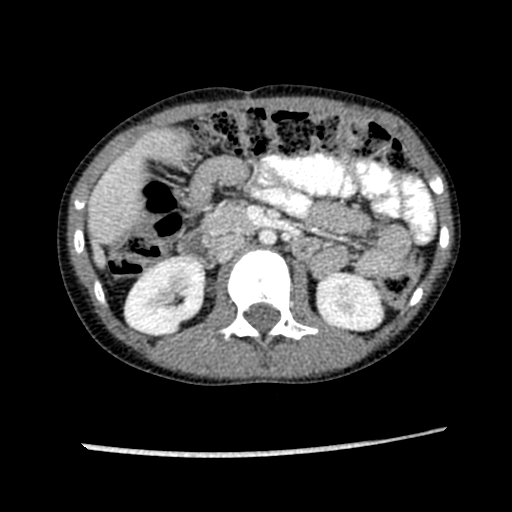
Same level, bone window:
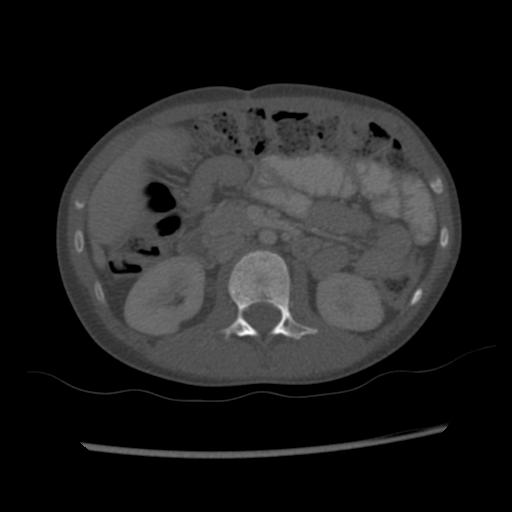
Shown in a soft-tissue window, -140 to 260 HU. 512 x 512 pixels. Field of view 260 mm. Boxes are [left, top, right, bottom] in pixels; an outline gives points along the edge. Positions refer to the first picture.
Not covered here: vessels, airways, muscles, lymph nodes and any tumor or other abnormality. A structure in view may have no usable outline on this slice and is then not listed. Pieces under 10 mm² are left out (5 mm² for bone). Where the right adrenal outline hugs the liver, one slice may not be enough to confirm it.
Pediatric CT, axial slice, 10 y, female, IV and oral contrast given.
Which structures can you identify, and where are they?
Spinal canal: [246, 303, 278, 329]
Liver: outline 161,127 175,127 185,133 189,142 187,160 182,167 173,167 152,159 145,161 146,177 140,186 141,216 111,243 100,244 104,252 104,264 98,267 93,260 87,226 90,196 106,170 120,155 141,136
Pancreas: [203, 203, 253, 236]
Duodenum: outline 198,228 201,232 201,237 204,244 214,258 215,263 211,267 206,267 198,258 192,255 181,254 177,249 177,246 183,235 187,232
Small intestine: outline 335,150 348,150 417,176 431,194 437,222 434,237 422,245 412,242 404,261 386,273 365,276 358,273 350,261 342,269 314,277 291,249 297,238 310,236 342,244 359,253 375,239 374,229 370,229 367,235 328,231 265,205 242,190 219,183 213,187 211,205 207,209 196,209 188,201 192,174 203,160 211,156 242,159 286,157
Large intestine: outline 153,179 165,182 179,196 185,210 183,233 165,257 148,266 139,275 112,278 106,269 108,250 141,220 144,211 142,186; outline 237,106 335,113 374,120 402,141 421,173 404,171 349,148 250,156 200,152 190,139 189,121 210,110; outline 414,248 420,250 423,257 423,265 419,276 402,308 396,309 387,305 382,300 378,289 377,278 399,268 408,259
Right kidney: outline 173,256 193,258 203,267 204,285 199,309 172,333 151,335 132,328 124,316 124,305 130,289 150,268
Left kidney: outline 338,272 352,274 372,283 384,313 379,325 366,331 357,331 329,325 322,318 316,304 318,281
Skeleton: [74, 230, 83, 251]; [94, 283, 103, 301]; outline 251,251 276,254 283,261 289,277 289,311 292,318 298,324 315,328 317,330 315,333 307,333 298,339 273,334 272,329 280,320 281,313 270,303 259,301 252,303 241,313 256,331 256,335 240,336 231,333 226,337 223,330 238,316 238,307 228,291 228,280 235,264; [410, 289, 422, 304]; [430, 178, 442, 193]; [440, 227, 448, 247]
Outer skin contour: outline 274,84 319,86 373,98 402,113 424,134 449,172 460,214 459,250 445,288 422,324 397,349 368,367 325,382 200,386 159,377 124,363 99,345 87,331 62,280 57,253 57,221 69,178 106,133 155,102 199,88 251,89